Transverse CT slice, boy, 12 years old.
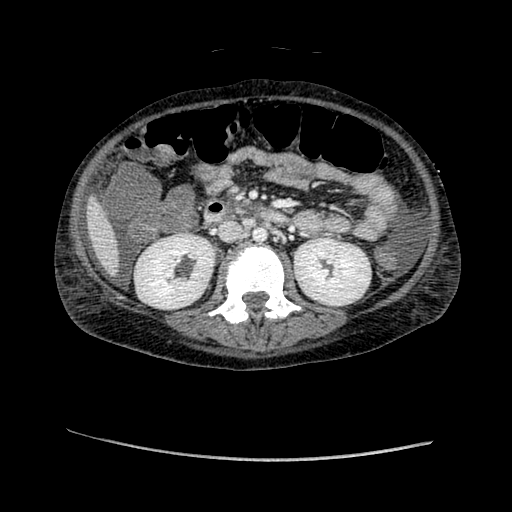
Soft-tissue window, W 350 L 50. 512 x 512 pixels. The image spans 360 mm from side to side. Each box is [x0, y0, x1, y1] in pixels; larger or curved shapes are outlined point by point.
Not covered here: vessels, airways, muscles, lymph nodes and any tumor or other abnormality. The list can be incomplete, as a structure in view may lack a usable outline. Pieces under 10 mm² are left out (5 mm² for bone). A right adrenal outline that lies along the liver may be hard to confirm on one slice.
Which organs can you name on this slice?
Liver, duodenum, small bowel, large bowel, right kidney and left kidney.
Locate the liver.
Outline 92,194 96,197 105,213 115,237 118,253 118,269 115,275 110,275 104,269 94,251 88,235 86,227 86,207 88,198; area 8.0 cm².
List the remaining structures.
- Duodenum: outline 213,196 217,196 240,206 248,206 253,204 266,206 289,216 290,223 286,226 283,226 263,219 251,217 206,222 203,218 205,205 207,201; area 7.1 cm²
- Small bowel: outline 247,145 272,154 294,152 311,162 320,162 354,175 382,174 396,193 400,210 386,231 373,242 345,234 318,236 303,233 294,225 296,213 313,208 360,220 369,197 351,191 343,183 322,178 313,179 307,191 277,184 263,178 267,170 265,166 255,165 248,158 231,167 234,181 230,186 220,193 208,195 194,175 194,164 219,165 237,149; area 36.4 cm²
- Large bowel: outline 256,100 316,105 368,122 381,132 385,140 389,167 383,171 359,174 310,159 291,149 271,149 247,136 239,140 219,163 204,163 189,155 168,166 155,168 151,165 149,169 161,182 161,200 178,184 188,183 191,186 199,224 194,231 164,232 149,242 129,240 125,223 110,218 102,204 106,184 125,156 121,143 147,122 167,114; [373, 243, 397, 270]; area 92.3 cm²
- Right kidney: outline 181,233 197,234 213,245 215,258 207,287 200,298 182,308 158,309 146,305 138,298 134,289 133,271 136,260 149,245; area 24.9 cm²
- Left kidney: outline 315,238 330,238 355,244 366,254 371,267 371,279 359,300 334,307 311,299 301,290 294,275 293,255 300,244; area 21.8 cm²
- Bone: outline 254,246 265,247 275,254 283,269 282,293 289,302 298,306 299,309 293,309 285,316 277,315 273,318 266,316 266,312 272,310 265,305 269,294 261,289 246,291 241,296 245,304 244,310 248,315 244,320 232,323 221,313 210,315 227,299 226,283 229,267 235,264 247,248
- Body surface (skin): outline 256,78 312,82 343,92 385,113 419,144 439,174 459,244 459,281 445,311 431,323 365,353 253,371 177,363 85,332 67,313 54,273 54,246 60,211 70,180 81,161 108,132 153,102 187,90 225,86